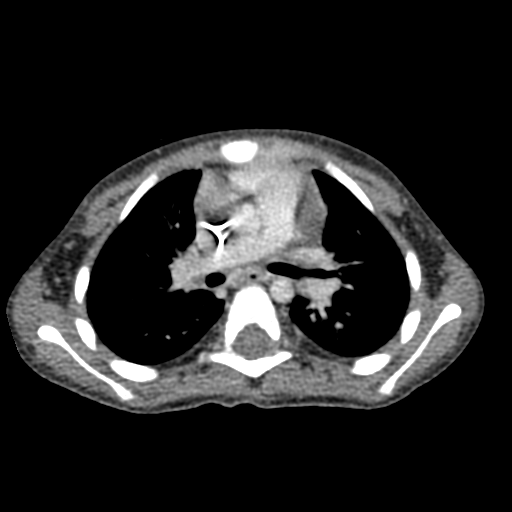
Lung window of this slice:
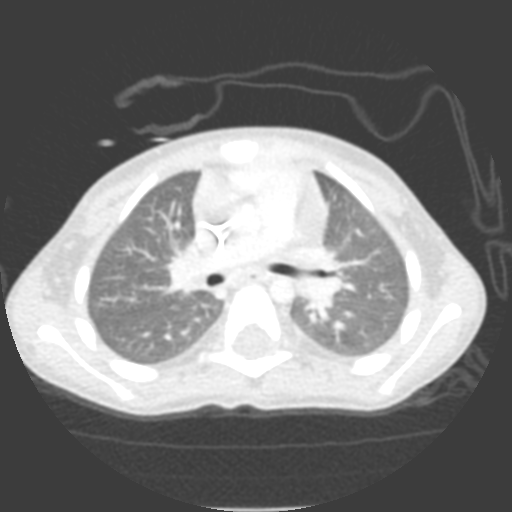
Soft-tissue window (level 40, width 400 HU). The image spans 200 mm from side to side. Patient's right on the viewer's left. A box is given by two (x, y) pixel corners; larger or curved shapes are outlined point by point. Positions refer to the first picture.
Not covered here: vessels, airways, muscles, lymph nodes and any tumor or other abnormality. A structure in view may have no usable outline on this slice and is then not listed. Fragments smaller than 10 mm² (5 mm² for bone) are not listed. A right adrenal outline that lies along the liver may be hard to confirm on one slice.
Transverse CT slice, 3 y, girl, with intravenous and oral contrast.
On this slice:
Spinal canal at (237, 328)-(269, 356). The right lung is at outline (190, 170) (200, 173) (191, 200) (195, 233) (182, 248) (173, 247) (173, 254) (166, 265) (169, 284) (158, 288) (170, 294) (205, 290) (223, 306) (215, 321) (182, 352) (156, 363) (137, 363) (111, 349) (96, 330) (88, 313) (90, 278) (105, 244) (140, 200) (167, 178); (206, 274)-(223, 285). Left lung: outline (316, 171) (338, 182) (375, 218) (395, 244) (405, 266) (408, 299) (401, 321) (385, 342) (361, 355) (345, 355) (324, 347) (290, 315) (293, 301) (300, 298) (305, 302) (304, 308) (311, 323) (327, 320) (334, 295) (342, 289) (354, 289) (351, 283) (343, 280) (342, 269) (364, 263) (361, 259) (340, 261) (336, 252) (324, 244) (328, 204) (320, 191) (314, 174). Esophagus at (235, 266)-(264, 281). Bones at outline (43, 325) (49, 325) (56, 329) (64, 341) (85, 363) (98, 373) (122, 386) (130, 393) (131, 397) (124, 399) (109, 383) (81, 365) (65, 348) (57, 343) (42, 339) (37, 332) (39, 328); (75, 268)-(88, 301); (76, 319)-(94, 349); (112, 360)-(155, 381); outline (154, 174) (156, 176) (156, 179) (152, 185) (140, 196) (127, 214) (124, 217) (121, 217) (121, 212) (130, 197) (144, 181); outline (280, 352) (288, 352) (290, 356) (257, 376) (245, 374) (224, 363) (214, 361) (211, 358) (213, 354) (225, 353) (229, 355) (242, 357) (246, 360) (256, 360) (264, 357) (273, 357); (222, 141)-(257, 162); outline (251, 284) (255, 284) (266, 291) (277, 320) (279, 335) (274, 339) (264, 328) (253, 322) (245, 324) (238, 331) (234, 339) (231, 342) (227, 342) (225, 340) (225, 330) (230, 307) (234, 302) (237, 293); outline (329, 163) (339, 169) (355, 182) (371, 203) (371, 208) (366, 206) (347, 186) (331, 173) (326, 166); (353, 354)-(388, 374); outline (452, 303) (456, 304) (459, 307) (459, 315) (442, 324) (431, 335) (420, 354) (397, 377) (389, 392) (382, 392) (380, 390) (382, 386) (416, 352) (444, 308); (402, 311)-(419, 342); (406, 253)-(420, 288). The skin surface is at outline (236, 128) (287, 128) (334, 138) (369, 154) (405, 185) (471, 267) (483, 296) (477, 328) (450, 365) (402, 399) (371, 409) (209, 405) (167, 413) (134, 413) (69, 391) (39, 375) (26, 362) (10, 326) (8, 300) (20, 277) (88, 192) (107, 174) (141, 154) (198, 134).